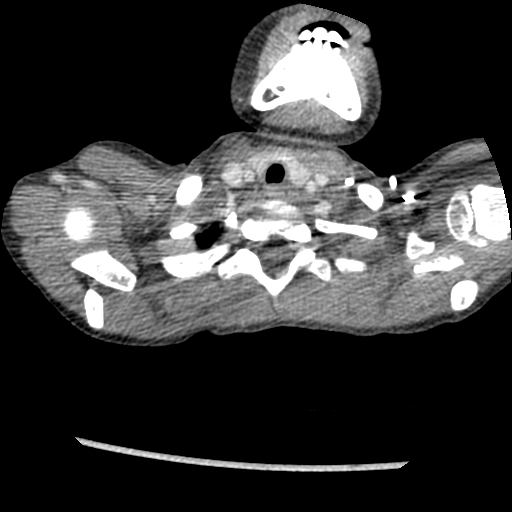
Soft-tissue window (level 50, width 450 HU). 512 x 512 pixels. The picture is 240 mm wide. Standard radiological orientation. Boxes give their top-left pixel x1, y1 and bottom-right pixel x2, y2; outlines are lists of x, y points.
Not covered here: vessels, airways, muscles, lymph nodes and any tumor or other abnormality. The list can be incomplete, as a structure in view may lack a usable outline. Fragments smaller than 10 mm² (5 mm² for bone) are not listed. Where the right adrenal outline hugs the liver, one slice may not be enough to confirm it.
Axial CT image, 5 y, male.
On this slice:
Right lung at outline [216, 221, 221, 223, 223, 226, 222, 234, 208, 248, 201, 250, 198, 249, 194, 241, 194, 235, 204, 225]. Vertebral canal: outline [270, 239, 283, 240, 287, 242, 292, 249, 292, 257, 289, 265, 279, 273, 269, 272, 260, 261, 259, 249, 265, 241]. Esophagus: x1=265 y1=183 x2=286 y2=198. The bone is at outline [72, 208, 83, 208, 89, 213, 89, 217, 93, 220, 93, 223, 91, 225, 93, 229, 90, 232, 90, 236, 81, 241, 71, 239, 64, 229, 65, 227, 63, 224, 66, 219, 66, 214]; outline [100, 250, 105, 250, 134, 275, 135, 282, 131, 290, 124, 291, 106, 285, 72, 266, 72, 262, 76, 258, 84, 254]; outline [90, 289, 92, 289, 102, 298, 103, 325, 98, 328, 92, 326, 88, 322, 86, 316, 84, 297, 86, 292]; outline [224, 244, 227, 245, 227, 251, 211, 265, 211, 268, 208, 271, 188, 278, 179, 278, 170, 273, 165, 268, 162, 261, 162, 259, 165, 257, 175, 256, 179, 254, 187, 254, 191, 252, 204, 253, 216, 246]; x1=170 y1=222 x2=196 y2=239; outline [191, 175, 197, 175, 200, 177, 201, 190, 189, 205, 180, 205, 177, 203, 176, 199, 177, 189, 181, 181]; outline [302, 247, 313, 248, 312, 251, 315, 258, 327, 262, 330, 270, 330, 277, 328, 280, 322, 279, 310, 271, 308, 269, 308, 264, 301, 265, 283, 288, 276, 295, 272, 295, 263, 284, 250, 274, 237, 273, 227, 278, 225, 277, 225, 273, 222, 275, 218, 273, 218, 267, 222, 263, 232, 257, 238, 250, 246, 248, 257, 256, 262, 271, 269, 278, 275, 280, 287, 272, 291, 261]; outline [232, 211, 236, 214, 237, 225, 239, 227, 248, 219, 254, 221, 287, 220, 291, 222, 293, 226, 303, 223, 310, 231, 310, 239, 305, 242, 299, 242, 293, 239, 288, 239, 279, 233, 270, 233, 266, 239, 251, 240, 243, 235, 238, 226, 236, 228, 233, 228, 226, 224, 225, 220, 228, 214]; outline [318, 27, 327, 32, 336, 32, 347, 43, 343, 46, 330, 41, 329, 45, 332, 49, 340, 50, 339, 56, 355, 80, 361, 104, 359, 116, 354, 120, 344, 119, 313, 97, 268, 110, 256, 109, 251, 104, 251, 97, 258, 82, 294, 45, 302, 45, 306, 41, 299, 37, 303, 31, 312, 32]; x1=262 y1=200 x2=295 y2=216; outline [317, 219, 342, 224, 361, 225, 373, 228, 377, 233, 373, 239, 365, 238, 347, 232, 329, 233, 322, 231, 316, 227]; x1=336 y1=258 x2=364 y2=271; outline [360, 184, 368, 184, 379, 190, 382, 195, 382, 202, 377, 209, 373, 210, 359, 197, 358, 186]; outline [412, 232, 415, 233, 421, 240, 425, 242, 432, 242, 434, 244, 433, 250, 431, 252, 420, 255, 416, 258, 417, 260, 424, 259, 426, 261, 429, 261, 438, 256, 444, 255, 448, 258, 450, 255, 456, 255, 462, 259, 463, 263, 448, 271, 431, 270, 427, 271, 419, 277, 416, 277, 413, 270, 417, 262, 415, 260, 411, 260, 406, 253, 408, 236]; outline [479, 184, 502, 190, 508, 220, 507, 237, 499, 241, 488, 239, 486, 245, 481, 247, 472, 245, 465, 240, 458, 240, 450, 232, 446, 219, 446, 211, 454, 195, 464, 193, 468, 197, 474, 187]; outline [463, 280, 473, 281, 477, 285, 477, 291, 474, 299, 467, 307, 462, 309, 454, 309, 451, 305, 451, 290, 458, 282]. Body surface (skin) at outline [294, 2, 355, 22, 369, 37, 379, 69, 381, 101, 373, 125, 355, 149, 357, 157, 365, 165, 381, 173, 393, 173, 455, 142, 474, 140, 484, 146, 510, 205, 510, 284, 461, 320, 406, 334, 359, 336, 302, 328, 274, 328, 238, 334, 203, 334, 170, 345, 145, 347, 111, 343, 84, 333, 60, 314, 1, 245, 1, 211, 12, 190, 25, 176, 57, 164, 97, 142, 130, 144, 168, 161, 182, 161, 196, 155, 236, 124, 230, 87, 244, 38, 263, 17].